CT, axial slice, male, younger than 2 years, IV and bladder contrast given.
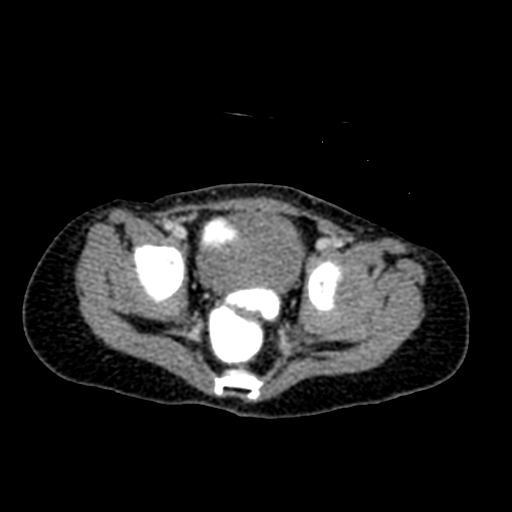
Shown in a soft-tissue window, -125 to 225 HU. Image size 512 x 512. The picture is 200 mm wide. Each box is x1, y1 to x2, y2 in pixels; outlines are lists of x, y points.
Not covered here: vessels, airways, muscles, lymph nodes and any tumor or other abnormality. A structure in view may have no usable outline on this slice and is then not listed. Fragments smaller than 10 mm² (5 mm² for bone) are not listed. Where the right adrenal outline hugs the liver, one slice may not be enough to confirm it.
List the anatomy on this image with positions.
- Large intestine: x1=197 y1=215 x2=248 y2=254; x1=222 y1=285 x2=281 y2=323
- Urinary bladder: outline [246, 211, 284, 216, 291, 221, 299, 235, 304, 260, 295, 282, 286, 292, 268, 285, 246, 284, 215, 293, 199, 280, 196, 266, 196, 256, 199, 254, 238, 256, 250, 249, 242, 229, 228, 217]
- Rectum: outline [218, 303, 223, 303, 252, 318, 263, 328, 263, 345, 252, 359, 239, 365, 230, 366, 222, 363, 214, 355, 208, 336, 207, 321, 210, 307]
- Bones: x1=135 y1=245 x2=183 y2=300; outline [233, 370, 253, 376, 261, 382, 261, 385, 258, 388, 259, 393, 255, 398, 248, 397, 252, 390, 247, 387, 225, 385, 221, 389, 221, 393, 216, 393, 214, 390, 215, 379, 228, 376, 229, 372]; x1=308 y1=262 x2=340 y2=310
- Skin surface: outline [230, 183, 281, 185, 309, 193, 437, 253, 457, 275, 469, 305, 468, 343, 458, 367, 436, 385, 397, 398, 306, 416, 262, 418, 195, 404, 157, 403, 80, 384, 60, 376, 39, 359, 25, 333, 25, 294, 41, 256, 70, 221, 112, 201, 143, 201]